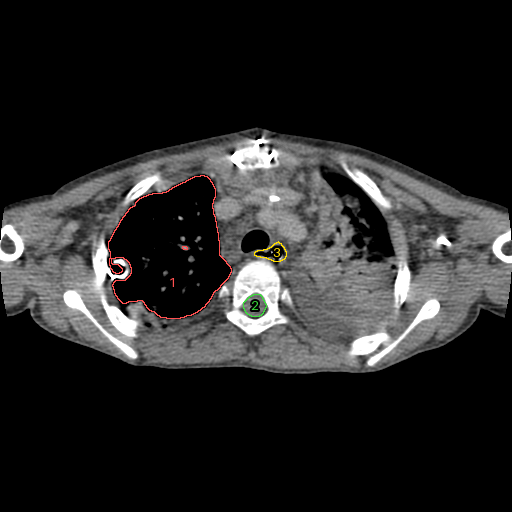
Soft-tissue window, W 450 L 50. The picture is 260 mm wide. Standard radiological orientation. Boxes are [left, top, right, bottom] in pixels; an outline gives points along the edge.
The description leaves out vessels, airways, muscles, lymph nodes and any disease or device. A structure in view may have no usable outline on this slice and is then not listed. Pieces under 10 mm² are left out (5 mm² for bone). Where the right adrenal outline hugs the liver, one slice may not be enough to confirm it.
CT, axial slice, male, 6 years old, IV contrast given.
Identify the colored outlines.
1: right lung
2: vertebral canal
3: esophagus
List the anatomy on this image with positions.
[{"structure": "vertebral canal", "location": ["[243, 294, 266, 316]"]},
{"structure": "right lung", "location": ["outline 200,175 207,176 215,188 212,207 219,254 231,268 228,278 204,307 180,318 160,317 141,300 122,303 112,284 115,280 124,280 131,268 125,259 116,257 111,262 118,264 122,271 113,272 108,249 108,241 120,220 139,198 165,192"]},
{"structure": "esophagus", "location": ["outline 278,241 281,243 286,251 286,256 284,259 280,261 273,261 265,257 254,255 255,251 266,249"]},
{"structure": "bone", "location": ["[0, 225, 23, 261]", "[64, 290, 90, 316]", "[93, 245, 108, 282]", "outline 104,303 109,306 117,308 127,318 133,320 136,323 132,335 126,335 114,326 108,317 104,307", "outline 109,335 129,346 134,352 134,356 132,357 120,349 110,339", "[128, 176, 157, 198]", "outline 252,262 264,262 268,264 277,275 279,281 277,309 284,319 281,323 275,323 258,333 248,333 228,318 229,312 234,309 234,284 236,279 241,270 with a hole 252,294 260,295 266,302 267,309 258,318 250,318 239,310 244,300", "[240, 152, 261, 166]", "[351, 332, 387, 354]", "outline 357,172 364,174 374,183 381,195 387,201 388,204 386,206 380,204 374,199 353,178 352,175", "outline 390,344 394,345 377,361 372,364 369,363 369,360 372,356 382,351", "[394, 267, 409, 301]", "[411, 300, 439, 326]", "[493, 233, 511, 262]"]},
{"structure": "body surface (skin)", "location": ["outline 246,129 265,129 358,146 502,207 510,214 510,300 499,311 480,317 451,341 388,367 369,372 318,373 277,373 242,367 136,365 59,337 3,303 0,229 1,213 9,206 25,198 51,192 93,170 144,152"]}]